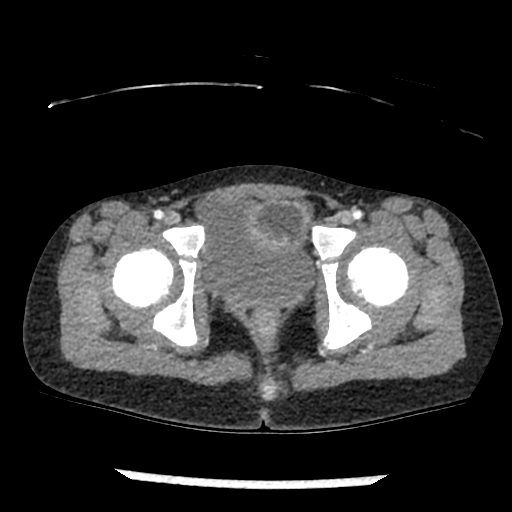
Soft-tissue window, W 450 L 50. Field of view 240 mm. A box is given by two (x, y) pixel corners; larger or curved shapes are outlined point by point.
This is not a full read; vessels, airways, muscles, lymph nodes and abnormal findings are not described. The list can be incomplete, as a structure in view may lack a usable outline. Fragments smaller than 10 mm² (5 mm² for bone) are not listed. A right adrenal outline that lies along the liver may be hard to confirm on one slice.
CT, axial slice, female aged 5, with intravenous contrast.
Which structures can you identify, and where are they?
The right femoral head is at outline (144, 249) (154, 249) (162, 253) (171, 265) (173, 276) (169, 290) (159, 299) (147, 305) (133, 305) (116, 294) (113, 288) (113, 277) (118, 262) (125, 255). The urinary bladder is at outline (228, 192) (243, 194) (255, 202) (250, 232) (258, 244) (265, 248) (296, 247) (308, 255) (314, 268) (314, 279) (306, 293) (276, 305) (253, 306) (211, 291) (203, 268) (206, 232) (195, 207) (207, 196). The small intestine is at outline (278, 200) (301, 200) (307, 201) (312, 205) (311, 218) (302, 244) (265, 246) (255, 239) (252, 233) (252, 217) (256, 208) (262, 202). Rectum: outline (259, 319) (272, 320) (276, 325) (275, 338) (272, 346) (268, 350) (265, 350) (260, 346) (254, 334) (253, 324) (256, 320). Uterus and cervix at (254, 307)-(279, 318). Left femoral head at outline (367, 248) (387, 248) (394, 252) (406, 267) (407, 288) (399, 298) (390, 303) (377, 305) (368, 301) (357, 295) (350, 284) (348, 276) (349, 264) (359, 252). Other bones at outline (181, 259) (196, 263) (193, 280) (192, 312) (197, 340) (194, 344) (189, 346) (178, 345) (153, 328) (153, 319) (155, 315) (168, 305) (174, 303) (183, 291) (184, 276) (179, 264); outline (193, 225) (200, 225) (203, 227) (203, 244) (198, 250) (196, 257) (185, 256) (182, 254) (180, 255) (162, 234) (166, 230) (171, 228) (188, 227); outline (317, 225) (325, 227) (345, 228) (355, 232) (355, 236) (344, 247) (342, 252) (338, 256) (333, 258) (326, 258) (323, 260) (318, 253) (312, 240) (312, 228); outline (336, 262) (338, 265) (335, 282) (339, 296) (347, 304) (351, 304) (367, 314) (370, 319) (371, 327) (344, 346) (331, 349) (324, 344) (324, 339) (329, 327) (329, 305) (322, 265). The skin surface is at outline (260, 164) (299, 168) (361, 186) (424, 198) (444, 207) (466, 226) (491, 274) (499, 303) (500, 324) (487, 362) (464, 398) (440, 409) (348, 429) (314, 433) (229, 433) (167, 425) (112, 411) (61, 393) (38, 377) (28, 361) (23, 342) (26, 298) (40, 256) (53, 234) (70, 216) (89, 204) (118, 194) (152, 188) (211, 170).